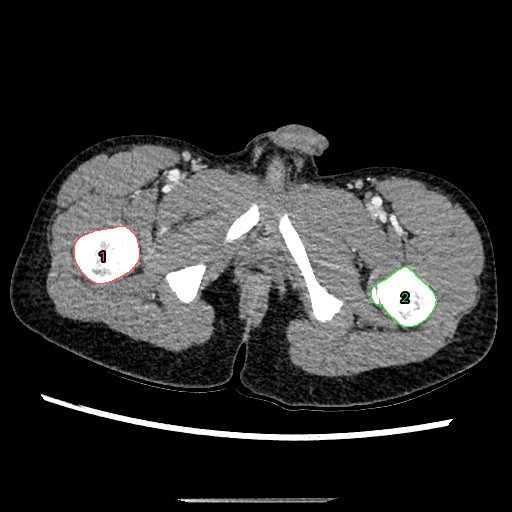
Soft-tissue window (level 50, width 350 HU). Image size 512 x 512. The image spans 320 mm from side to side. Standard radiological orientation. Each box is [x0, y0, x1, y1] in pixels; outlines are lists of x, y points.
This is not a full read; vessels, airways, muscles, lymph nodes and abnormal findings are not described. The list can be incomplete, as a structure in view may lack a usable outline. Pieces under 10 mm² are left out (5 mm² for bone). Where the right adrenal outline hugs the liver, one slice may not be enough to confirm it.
Transverse CT slice, 10-year-old boy, with intravenous contrast.
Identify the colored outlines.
1: right proximal femur
2: left proximal femur
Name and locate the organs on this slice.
| Label | Position |
|---|---|
| Right proximal femur | outline 116,226 126,226 135,234 139,247 139,259 135,266 124,275 109,282 95,283 88,279 77,266 74,259 74,244 84,234 |
| Left proximal femur | outline 404,266 412,270 427,284 436,298 435,306 429,316 413,326 399,324 386,312 381,304 375,304 371,298 371,289 376,283 |
| Other bones | [166, 264, 205, 302]; outline 253,205 257,207 259,213 257,222 240,236 228,240 227,234 231,225; outline 284,215 287,216 303,244 316,281 330,295 342,303 339,310 329,320 319,320 313,314 311,299 304,276 279,229 280,220 |
| Skin surface | outline 287,125 305,126 323,138 323,150 314,161 321,176 375,166 405,168 437,176 455,186 471,201 489,234 497,283 497,323 493,341 473,366 436,385 390,401 354,407 303,407 258,395 243,385 240,376 247,355 245,343 240,345 232,365 232,375 225,383 215,387 171,387 136,379 88,361 45,340 18,318 10,297 16,260 46,190 78,154 104,140 136,134 174,138 209,152 228,153 238,150 260,134 |